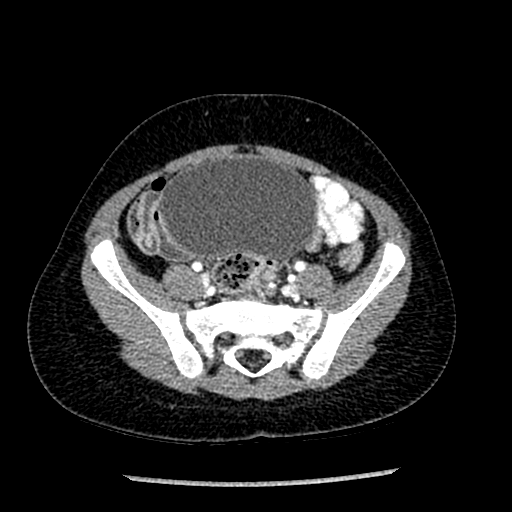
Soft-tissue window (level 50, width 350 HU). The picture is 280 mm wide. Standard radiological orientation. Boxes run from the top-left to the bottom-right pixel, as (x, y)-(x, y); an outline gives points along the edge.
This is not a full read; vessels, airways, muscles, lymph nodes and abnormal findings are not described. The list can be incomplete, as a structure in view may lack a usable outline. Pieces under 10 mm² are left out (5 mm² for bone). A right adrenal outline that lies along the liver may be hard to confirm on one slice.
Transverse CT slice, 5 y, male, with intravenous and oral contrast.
On this slice:
[{"structure": "small bowel", "location": ["outline (164, 176) (167, 178) (159, 192) (156, 204) (159, 222) (168, 241) (179, 251) (191, 258) (188, 261) (168, 261) (142, 250) (134, 242) (128, 230) (127, 217) (132, 203) (153, 180)", "outline (313, 175) (324, 175) (336, 180) (346, 188) (352, 198) (360, 205) (363, 211) (363, 232) (357, 239) (337, 243) (333, 248) (327, 244) (328, 231) (325, 226) (320, 224) (320, 199) (310, 179)"]},
{"structure": "large bowel", "location": ["outline (232, 254) (244, 254) (260, 260) (276, 262) (279, 271) (274, 277) (252, 291) (240, 294) (226, 293) (221, 291) (214, 284) (211, 276) (211, 269) (218, 259)", "(306, 228)-(325, 253)", "outline (359, 240) (363, 243) (363, 256) (360, 262) (351, 270) (343, 269) (338, 265) (337, 262) (338, 253) (350, 244)"]},
{"structure": "bladder", "location": ["outline (238, 154) (277, 161) (299, 174) (313, 189) (318, 203) (316, 226) (309, 240) (291, 255) (269, 259) (233, 251) (199, 257) (182, 250) (168, 237) (159, 206) (169, 180) (193, 164)"]},
{"structure": "bone", "location": ["outline (104, 240) (110, 241) (118, 265) (130, 285) (152, 305) (178, 315) (183, 335) (193, 346) (201, 360) (202, 368) (198, 374) (188, 377) (181, 372) (166, 339) (156, 324) (134, 301) (116, 289) (101, 274) (92, 261) (91, 254) (94, 248)", "outline (253, 301) (272, 306) (286, 305) (294, 309) (319, 308) (321, 319) (315, 333) (303, 345) (294, 361) (285, 360) (279, 367) (261, 375) (250, 376) (224, 361) (222, 351) (228, 351) (239, 344) (236, 333) (226, 330) (215, 335) (208, 345) (212, 349) (210, 357) (187, 326) (186, 316) (189, 311) (218, 303) with a hole (286, 330) (293, 334) (295, 340) (285, 350) (264, 337) with a hole (239, 347) (265, 349) (271, 354) (271, 359) (254, 374) (235, 359) (233, 354)", "outline (387, 243) (391, 243) (401, 250) (405, 259) (403, 265) (356, 316) (341, 339) (326, 372) (318, 378) (307, 376) (303, 371) (304, 361) (316, 341) (322, 336) (328, 314) (342, 312) (365, 293) (380, 267)"]},
{"structure": "body surface (skin)", "location": ["outline (219, 93) (286, 94) (318, 102) (339, 112) (376, 144) (424, 213) (453, 294) (455, 338) (440, 377) (424, 396) (405, 410) (367, 425) (316, 435) (264, 437) (219, 444) (171, 443) (126, 435) (82, 421) (65, 410) (38, 378) (28, 348) (30, 301) (42, 271) (90, 182) (114, 148) (145, 119) (177, 102)"]}]